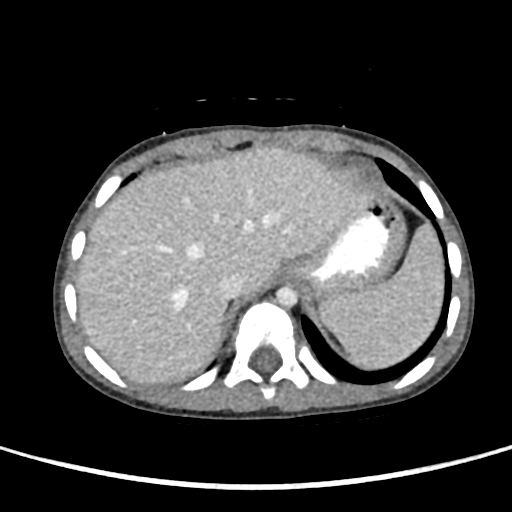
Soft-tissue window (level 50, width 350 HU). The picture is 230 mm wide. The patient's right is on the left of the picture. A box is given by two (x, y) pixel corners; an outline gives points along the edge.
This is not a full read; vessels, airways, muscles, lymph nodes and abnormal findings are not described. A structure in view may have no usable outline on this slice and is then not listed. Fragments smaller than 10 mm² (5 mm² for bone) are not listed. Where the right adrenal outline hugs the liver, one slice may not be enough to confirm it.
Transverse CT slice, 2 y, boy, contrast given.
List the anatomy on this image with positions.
[{"structure": "vertebral canal", "location": ["(251, 346)-(280, 373)"]},
{"structure": "left lung", "location": ["outline (442, 318) (443, 321) (435, 340) (418, 361) (394, 377) (371, 383) (352, 381) (340, 377) (330, 371) (323, 364) (312, 347) (302, 324) (304, 319) (308, 320) (315, 327) (329, 349) (349, 366) (360, 372) (374, 373) (398, 366) (413, 356) (430, 339) (439, 326)", "outline (379, 161) (383, 161) (393, 167) (415, 187) (427, 205) (430, 211) (429, 215) (427, 215) (386, 180) (378, 163)"], "area": "area 5.7 cm²"},
{"structure": "heart", "location": ["(332, 159)-(373, 187)"], "area": "area 1.8 cm²"},
{"structure": "esophagus", "location": ["(286, 262)-(313, 278)"]},
{"structure": "liver", "location": ["outline (265, 148) (280, 148) (304, 156) (323, 166) (344, 185) (370, 190) (375, 195) (350, 211) (313, 251) (282, 259) (275, 272) (261, 284) (245, 291) (242, 278) (237, 273) (225, 273) (219, 288) (229, 301) (223, 312) (219, 340) (211, 357) (200, 368) (181, 378) (163, 382) (142, 381) (125, 374) (91, 342) (79, 308) (80, 269) (96, 220) (118, 195) (149, 174)"], "area": "area 79.7 cm²"},
{"structure": "spleen", "location": ["outline (422, 224) (429, 225) (435, 233) (443, 260) (443, 293) (437, 319) (426, 338) (404, 358) (383, 367) (359, 367) (322, 320) (319, 304) (328, 296) (365, 288) (392, 276) (399, 269) (416, 230)"], "area": "area 19.9 cm²"},
{"structure": "stomach", "location": ["outline (373, 199) (393, 203) (405, 221) (405, 244) (393, 268) (382, 278) (362, 287) (324, 294) (317, 292) (311, 284) (315, 272) (313, 257) (354, 210)"], "area": "area 12.5 cm²"},
{"structure": "bone", "location": ["(64, 285)-(76, 319)", "(71, 232)-(85, 259)", "outline (86, 347) (91, 348) (117, 374) (124, 384) (123, 386) (111, 381) (90, 362) (85, 354)", "(95, 176)-(120, 206)", "(184, 369)-(215, 390)", "outline (262, 303) (269, 303) (283, 310) (291, 322) (294, 357) (307, 377) (307, 383) (302, 387) (298, 387) (286, 377) (272, 381) (272, 376) (283, 365) (283, 360) (278, 349) (264, 338) (251, 352) (247, 361) (247, 367) (261, 380) (257, 382) (247, 378) (232, 386) (225, 383) (237, 354) (236, 338) (242, 319) (253, 306)", "(299, 347)-(334, 383)", "(395, 358)-(433, 388)", "(420, 181)-(442, 217)", "(447, 297)-(460, 335)", "(448, 242)-(461, 276)"]},
{"structure": "body surface (skin)", "location": ["outline (222, 124) (331, 124) (350, 127) (390, 142) (424, 171) (457, 220) (473, 279) (473, 317) (469, 336) (458, 360) (440, 380) (411, 398) (381, 407) (295, 419) (224, 421) (162, 415) (130, 407) (103, 394) (74, 370) (56, 333) (53, 287) (60, 247) (76, 210) (103, 171) (135, 144) (175, 130)"]}]